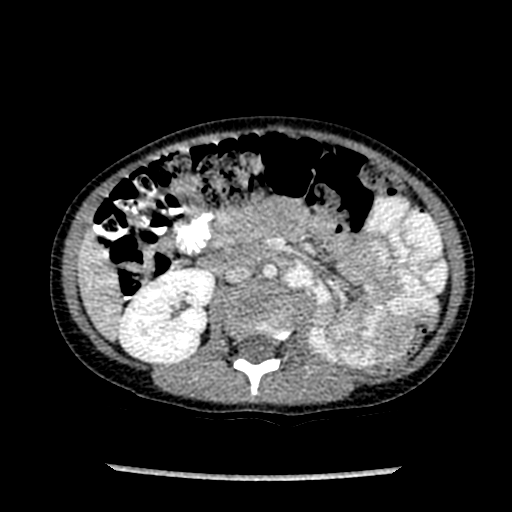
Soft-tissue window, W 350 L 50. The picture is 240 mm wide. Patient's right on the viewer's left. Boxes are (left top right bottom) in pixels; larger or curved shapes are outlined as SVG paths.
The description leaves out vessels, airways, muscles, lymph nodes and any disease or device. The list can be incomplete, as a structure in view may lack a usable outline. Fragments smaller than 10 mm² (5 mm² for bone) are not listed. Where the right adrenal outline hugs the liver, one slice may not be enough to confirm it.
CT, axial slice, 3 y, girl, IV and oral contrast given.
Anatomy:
Liver: outline M88 229L91 231L93 243L113 270L119 292L120 313L115 339L112 342L100 332L92 321L78 284L77 255Z. Large intestine at outline M272 131L294 137L311 136L367 155L403 182L420 207H415L404 194H381L359 233H334L331 220L300 199L257 191L233 205L214 208L203 201L192 181L184 177L153 199L138 224L143 240L171 250L175 262L143 282L124 301L114 265L96 241L92 228L93 212L113 185L134 166L169 152L199 144H216L226 136Z; (366 360 395 378); (405 325 427 357). The right kidney is at outline M190 268L208 270L215 279L209 300L203 305L206 325L199 334L197 348L187 357L167 363L144 361L129 354L120 343L118 332L132 298L164 274Z. The small intestine is at outline M183 182L187 183L192 195L211 211L234 208L258 194L300 202L327 220L329 234L333 238L363 236L380 199L404 198L414 210L428 215L439 231L447 262V279L438 294L441 305L439 321L435 324L417 322L407 351L394 363L343 368L318 357L308 345L315 316L314 298L309 293L287 287L282 274L292 269L301 257L321 277L337 302L345 306L354 300L356 290L344 281L334 260L311 236L291 242L279 235H271L201 250L192 260L181 261L173 247L147 239L141 226L152 204Z. Duodenum: (199 247 293 273). Spinal canal at (238 334 278 363). Skeleton: outline M238 359H244L254 365L260 364L266 360L271 359L278 360L279 363L277 369L266 372L260 377L257 385V392L255 394H252V384L248 375L245 372L234 367V363Z. Outer skin contour: outline M253 116L320 120L375 139L423 171L458 213L473 254L474 288L470 310L449 355L427 379L409 392L370 407L307 415L192 411L140 397L100 377L77 358L62 336L51 304L50 259L58 227L77 194L119 160L166 135L215 120Z.